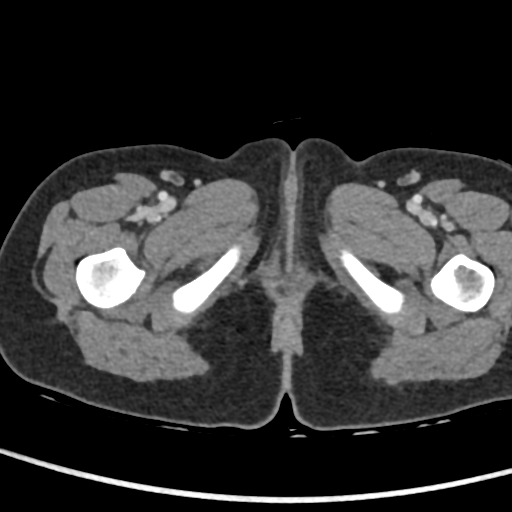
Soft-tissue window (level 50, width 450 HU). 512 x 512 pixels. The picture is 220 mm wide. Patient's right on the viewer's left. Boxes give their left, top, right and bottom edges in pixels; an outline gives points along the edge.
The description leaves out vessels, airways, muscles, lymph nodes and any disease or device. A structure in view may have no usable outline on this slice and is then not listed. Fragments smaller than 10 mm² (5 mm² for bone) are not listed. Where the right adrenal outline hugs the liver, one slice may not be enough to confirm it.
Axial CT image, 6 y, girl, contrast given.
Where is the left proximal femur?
Outline (459, 255) (485, 266) (493, 276) (493, 286) (488, 299) (481, 307) (474, 311) (460, 309) (442, 300) (432, 289) (432, 280) (452, 258).
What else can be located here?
Right proximal femur: outline (114, 248) (123, 249) (129, 260) (144, 274) (126, 299) (108, 307) (97, 306) (87, 300) (80, 290) (76, 275) (77, 268) (85, 258)
Other bones: outline (234, 247) (238, 250) (237, 261) (208, 296) (190, 312) (183, 312) (176, 309) (173, 304) (173, 294) (179, 288) (193, 281) (210, 269); outline (344, 251) (351, 254) (380, 281) (398, 291) (402, 295) (401, 307) (398, 311) (391, 313) (385, 312) (371, 299) (344, 265) (341, 257)
Skin surface: outline (268, 138) (287, 141) (321, 139) (359, 156) (415, 147) (478, 154) (510, 162) (510, 401) (476, 407) (434, 422) (398, 425) (370, 432) (316, 430) (286, 414) (250, 429) (173, 428) (48, 391) (25, 380) (1, 362) (1, 236) (32, 192) (51, 172) (77, 156) (106, 148) (165, 144) (217, 155)